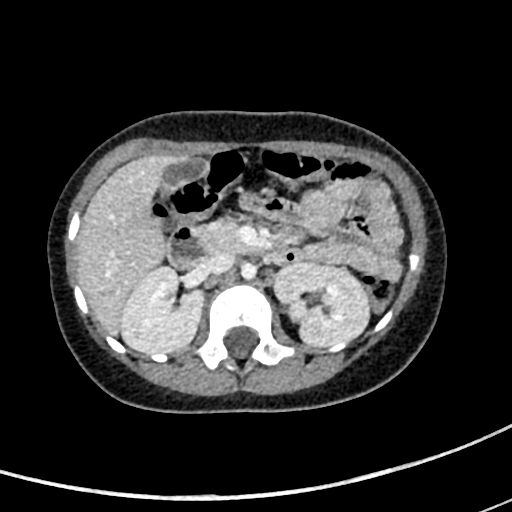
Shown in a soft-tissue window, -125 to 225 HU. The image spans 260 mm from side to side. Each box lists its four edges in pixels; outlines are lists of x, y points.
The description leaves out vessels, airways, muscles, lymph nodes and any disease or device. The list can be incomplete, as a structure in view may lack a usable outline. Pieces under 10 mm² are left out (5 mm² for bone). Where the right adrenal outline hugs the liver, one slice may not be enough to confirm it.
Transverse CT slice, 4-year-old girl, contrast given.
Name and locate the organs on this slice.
Liver at outline (156, 155) (185, 156) (163, 166) (150, 200) (151, 215) (160, 219) (163, 227) (163, 258) (127, 295) (118, 332) (113, 335) (94, 314) (78, 276) (77, 246) (82, 220) (93, 196) (107, 179) (134, 160). Right kidney: outline (164, 266) (172, 268) (177, 275) (177, 288) (169, 299) (172, 309) (175, 311) (181, 306) (180, 299) (183, 295) (200, 289) (203, 295) (201, 313) (195, 335) (189, 343) (162, 353) (145, 353) (132, 348) (124, 340) (121, 332) (122, 316) (128, 298) (138, 283). Large intestine: outline (231, 149) (240, 150) (243, 154) (245, 170) (241, 181) (228, 189) (218, 206) (203, 223) (193, 228) (189, 225) (179, 225) (166, 235) (163, 221) (152, 214) (152, 199) (156, 189) (159, 187) (166, 192) (174, 192) (203, 178) (210, 169) (210, 156) (215, 152); left=258, top=149, right=336, bottom=181; left=361, top=273, right=395, bottom=315. The gallbladder is at left=160, top=158, right=208, bottom=190. Duodenum at left=167, top=226, right=210, bottom=270; left=246, top=247, right=304, bottom=265. The pancreas is at left=193, top=221, right=244, bottom=254. Spinal canal: left=224, top=327, right=256, bottom=358. The small intestine is at outline (344, 160) (359, 160) (371, 165) (391, 191) (403, 225) (402, 271) (398, 281) (350, 265) (306, 260) (303, 247) (310, 242) (327, 240) (329, 235) (308, 235) (301, 242) (296, 236) (290, 236) (285, 240) (287, 247) (274, 247) (272, 243) (281, 238) (281, 232) (273, 233) (263, 224) (250, 225) (246, 222) (239, 203) (242, 194) (253, 192) (260, 197) (279, 196) (295, 203) (307, 190) (321, 187) with a hole (343, 216) (350, 219) (356, 233) (354, 243) (336, 233) (335, 227); left=278, top=176, right=303, bottom=191. The left kidney is at outline (304, 262) (344, 268) (360, 283) (367, 298) (369, 317) (357, 337) (327, 347) (310, 345) (301, 338) (301, 324) (290, 317) (289, 306) (276, 296) (274, 283) (282, 269). Bones: left=69, top=214, right=79, bottom=239; left=75, top=287, right=87, bottom=312; left=107, top=337, right=124, bottom=352; left=152, top=354, right=166, bottom=361; outline (242, 285) (254, 288) (265, 298) (271, 312) (270, 331) (273, 339) (281, 346) (292, 348) (293, 353) (284, 356) (274, 364) (265, 364) (255, 359) (252, 355) (260, 342) (260, 337) (256, 329) (242, 323) (225, 331) (222, 342) (227, 355) (215, 367) (210, 368) (198, 350) (208, 339) (212, 303) (225, 291); left=331, top=343, right=344, bottom=351; left=376, top=312, right=391, bottom=330; left=410, top=255, right=418, bottom=269. Skin surface: outline (203, 109) (304, 111) (340, 118) (388, 141) (427, 182) (439, 206) (445, 229) (447, 267) (443, 298) (435, 325) (420, 351) (399, 374) (381, 387) (348, 401) (299, 411) (168, 413) (119, 401) (102, 390) (76, 361) (58, 325) (48, 272) (48, 229) (64, 186) (95, 148) (127, 126) (161, 113).